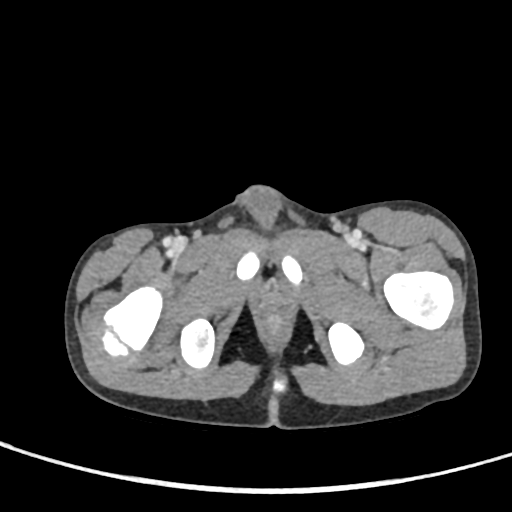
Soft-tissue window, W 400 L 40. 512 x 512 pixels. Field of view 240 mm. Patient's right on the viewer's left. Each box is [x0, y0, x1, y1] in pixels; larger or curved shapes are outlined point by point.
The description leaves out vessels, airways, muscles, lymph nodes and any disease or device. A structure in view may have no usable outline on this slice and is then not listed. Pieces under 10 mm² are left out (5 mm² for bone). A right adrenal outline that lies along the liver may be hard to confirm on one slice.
Axial CT, 5-year-old male, with contrast.
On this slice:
- Right proximal femur: outline 145,286 155,288 162,297 162,307 149,338 140,350 133,348 125,357 108,353 104,349 102,341 106,328 103,319 104,314 131,292; 6.5 cm²
- Left proximal femur: outline 420,271 439,273 451,285 451,307 444,322 435,329 422,327 408,321 390,307 385,296 384,283 391,275; 6.9 cm²
- Other bones: [180, 319, 214, 368]; [237, 252, 259, 279]; [282, 256, 302, 284]; [328, 322, 363, 364]
- Skin surface: outline 253,186 273,188 315,210 335,211 373,202 410,200 427,204 451,220 471,250 477,273 481,354 468,385 457,395 409,415 332,431 284,431 175,421 118,407 86,388 72,368 64,336 66,292 72,272 85,250 102,236 128,226 198,218